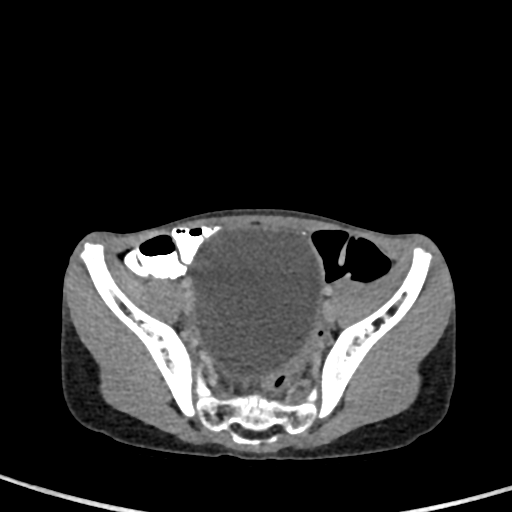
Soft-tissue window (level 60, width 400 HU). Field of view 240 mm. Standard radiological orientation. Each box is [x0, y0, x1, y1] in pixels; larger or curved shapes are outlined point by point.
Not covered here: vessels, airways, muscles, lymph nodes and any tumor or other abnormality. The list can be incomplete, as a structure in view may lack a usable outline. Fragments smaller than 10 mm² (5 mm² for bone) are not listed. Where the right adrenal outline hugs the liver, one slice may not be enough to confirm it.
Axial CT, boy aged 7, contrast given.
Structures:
The small intestine is at outline 199,225 220,225 221,227 212,232 200,244 190,263 186,263 179,256 177,242 172,232 172,229 176,226. The large intestine is at [124, 232, 187, 279]; outline 318,321 321,322 324,328 324,334 300,370 295,375 291,375 286,369 286,367 306,347 314,333; outline 322,228 340,228 368,238 390,257 392,263 390,271 371,283 358,283 350,279 325,283 322,262 309,236 310,231. Urinary bladder: outline 236,226 296,230 310,242 321,265 320,302 309,339 287,364 260,378 236,377 220,368 201,345 192,318 191,270 195,256 211,235. Rectum at [262, 370, 289, 394]. Skeleton at outline 86,243 103,247 107,270 121,292 137,308 169,326 183,344 191,368 193,415 188,416 182,411 145,344 99,294 81,257; outline 199,377 209,391 209,395 220,402 256,396 283,406 311,403 316,410 313,420 298,433 290,433 283,423 274,423 265,428 254,429 237,421 233,421 226,428 216,431 206,426 197,412 197,403 200,398 197,392; [232, 434, 258, 444]; [268, 437, 275, 442]; [310, 390, 315, 401]; outline 415,248 420,248 431,256 417,297 404,315 367,351 337,403 328,414 320,417 322,372 328,354 346,328 378,310 400,288 410,270. Outer skin contour: outline 239,208 300,211 379,234 418,234 435,244 447,264 453,283 456,368 449,406 431,430 407,445 378,453 313,460 246,460 135,447 102,435 75,418 66,404 61,384 60,327 64,274 76,246 96,232 147,232 201,214.